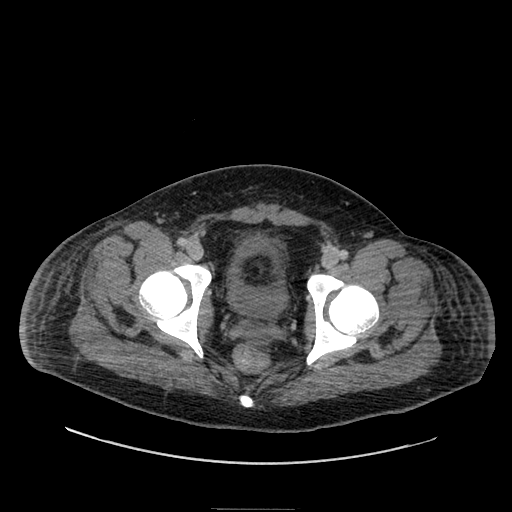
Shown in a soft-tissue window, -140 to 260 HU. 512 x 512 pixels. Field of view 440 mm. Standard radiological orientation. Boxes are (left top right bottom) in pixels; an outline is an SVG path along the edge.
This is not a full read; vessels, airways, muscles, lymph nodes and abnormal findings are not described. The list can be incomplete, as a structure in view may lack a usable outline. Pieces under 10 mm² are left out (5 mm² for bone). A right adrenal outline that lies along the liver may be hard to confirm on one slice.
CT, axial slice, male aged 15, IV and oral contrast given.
Structures:
Head of the right femur: (139 272 186 318)
Bladder: outline M254 235L272 238L281 248L285 260L288 299L282 311L270 320L235 312L226 302L230 258L244 240Z
Rectum: (234 343 270 374)
Head of the left femur: (329 286 379 334)
Remaining bones: outline M186 264L205 268L211 276L200 300L196 320V333L198 343L201 347V357L189 344L161 330L156 321L160 318L166 319L174 316L181 310L184 311L191 306V284L187 279L174 271L175 268Z; (240 396 251 406); outline M322 274L330 275L343 283L341 287L333 289L327 294L322 310L323 319L332 326L334 325L343 333L353 335L356 340L349 347L328 352L309 364L307 357L314 346L316 322L314 302L308 290L307 283L313 275Z
Body surface (skin): outline M241 164L289 166L330 178L369 201L406 234L437 244L468 264L487 290L495 320L493 349L480 377L471 385L402 413L378 415L300 433H267L202 427L147 413L39 371L28 362L18 334L22 303L37 269L61 242L89 224L169 184L209 170Z